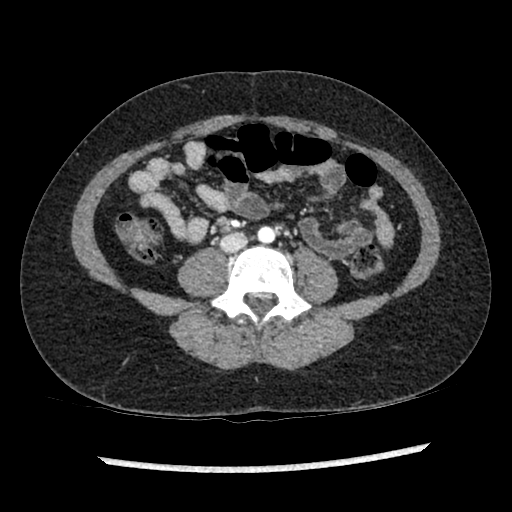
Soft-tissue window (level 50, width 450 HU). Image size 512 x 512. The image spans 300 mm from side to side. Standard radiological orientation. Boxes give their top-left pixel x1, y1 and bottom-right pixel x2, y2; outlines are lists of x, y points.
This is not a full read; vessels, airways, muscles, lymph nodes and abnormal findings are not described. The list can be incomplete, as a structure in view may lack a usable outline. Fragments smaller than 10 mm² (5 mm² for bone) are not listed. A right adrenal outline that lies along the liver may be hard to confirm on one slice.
Transverse CT slice, female, 9 years old, IV contrast given.
Structures:
Large intestine at outline [123, 211, 130, 212, 139, 218, 154, 218, 163, 226, 162, 237, 153, 244, 157, 256, 154, 263, 146, 264, 139, 261, 121, 244, 116, 234, 114, 221, 116, 216]; outline [246, 122, 264, 123, 269, 126, 270, 138, 277, 150, 278, 159, 276, 164, 264, 171, 252, 174, 238, 155, 226, 153, 217, 157, 214, 168, 208, 166, 205, 163, 204, 135, 209, 132, 232, 137, 236, 134, 237, 129]; outline [367, 242, 371, 242, 379, 250, 383, 261, 384, 270, 381, 273, 370, 275, 364, 278, 355, 278, 350, 271, 350, 261, 357, 248]. The small intestine is at outline [191, 140, 198, 140, 203, 144, 205, 153, 200, 167, 196, 170, 188, 167, 185, 176, 170, 175, 161, 179, 158, 190, 177, 205, 184, 220, 197, 216, 209, 221, 207, 232, 195, 245, 178, 241, 162, 215, 153, 207, 142, 206, 139, 202, 140, 195, 133, 191, 127, 183, 131, 172, 141, 170, 154, 157, 160, 157, 169, 162, 183, 163, 185, 157, 181, 147, 185, 142]; outline [222, 155, 235, 156, 242, 162, 249, 178, 248, 189, 250, 192, 259, 195, 267, 203, 273, 201, 281, 202, 285, 205, 284, 207, 280, 210, 273, 210, 265, 217, 258, 219, 247, 218, 230, 210, 219, 213, 208, 207, 197, 194, 195, 187, 200, 184, 208, 184, 218, 190, 224, 188, 224, 180, 217, 167, 218, 158]; outline [277, 130, 325, 138, 339, 163, 352, 152, 367, 154, 377, 162, 377, 183, 383, 191, 377, 202, 387, 212, 395, 231, 391, 249, 385, 249, 374, 237, 358, 245, 346, 257, 334, 259, 316, 251, 304, 240, 297, 224, 309, 216, 316, 219, 319, 232, 328, 240, 342, 238, 343, 235, 335, 228, 350, 219, 374, 231, 373, 222, 377, 217, 372, 210, 359, 206, 369, 197, 368, 191, 351, 182, 343, 184, 332, 199, 312, 201, 306, 197, 324, 192, 316, 174, 304, 172, 290, 182, 267, 183, 258, 179, 257, 175, 279, 166, 279, 150, 272, 137]. Skeleton: outline [251, 248, 269, 248, 282, 254, 292, 271, 295, 293, 310, 307, 290, 320, 274, 315, 265, 321, 266, 314, 279, 303, 277, 295, 264, 291, 246, 292, 242, 301, 257, 318, 254, 321, 248, 314, 242, 312, 230, 317, 223, 309, 213, 305, 213, 300, 223, 294, 228, 287, 229, 275, 236, 258]. Outer skin contour at outline [267, 70, 320, 74, 366, 92, 395, 112, 443, 164, 471, 208, 489, 261, 489, 310, 475, 346, 450, 377, 423, 395, 359, 411, 172, 419, 125, 413, 91, 401, 69, 387, 44, 361, 30, 336, 22, 312, 22, 253, 44, 192, 79, 143, 109, 113, 135, 95, 165, 82, 197, 74].